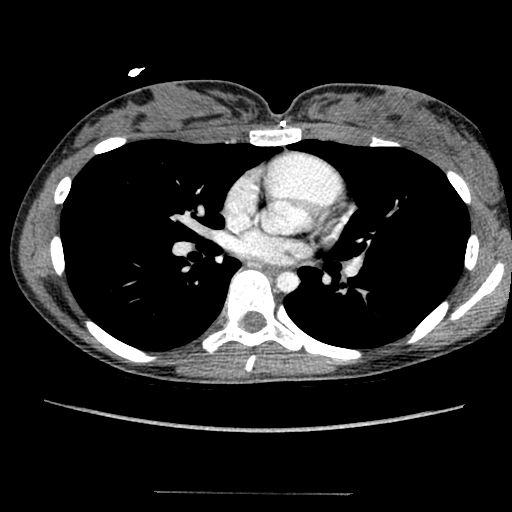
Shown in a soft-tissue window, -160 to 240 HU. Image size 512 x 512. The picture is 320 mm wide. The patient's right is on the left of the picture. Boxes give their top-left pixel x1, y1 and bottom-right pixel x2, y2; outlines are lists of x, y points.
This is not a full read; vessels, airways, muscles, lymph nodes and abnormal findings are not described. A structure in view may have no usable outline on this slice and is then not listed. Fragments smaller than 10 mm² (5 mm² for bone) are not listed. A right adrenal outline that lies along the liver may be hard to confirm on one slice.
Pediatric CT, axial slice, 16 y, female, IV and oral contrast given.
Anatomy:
[{"structure": "vertebral canal", "location": ["x1=241 y1=312 x2=264 y2=331"]},
{"structure": "right lung", "location": ["outline [147, 140, 171, 140, 199, 146, 250, 144, 271, 150, 268, 157, 247, 168, 225, 192, 217, 211, 223, 218, 221, 227, 211, 227, 201, 221, 206, 217, 206, 209, 198, 199, 195, 208, 192, 206, 182, 213, 173, 211, 167, 216, 202, 240, 218, 246, 220, 251, 213, 257, 217, 264, 222, 264, 226, 257, 239, 263, 229, 278, 223, 304, 213, 320, 196, 337, 168, 349, 135, 347, 109, 333, 82, 308, 68, 281, 60, 232, 64, 203, 74, 179, 83, 168, 99, 154] with a hole [204, 182, 206, 184, 196, 196, 193, 192] with a hole [180, 239, 195, 241, 200, 250, 189, 254, 188, 258, 197, 263, 187, 274, 179, 271, 187, 261, 169, 251, 172, 243] with a hole [137, 277, 140, 279, 136, 283, 120, 287]"]},
{"structure": "left lung", "location": ["outline [304, 140, 358, 148, 408, 150, 438, 168, 465, 206, 469, 234, 463, 264, 455, 282, 412, 329, 392, 341, 373, 347, 333, 345, 299, 327, 284, 306, 286, 297, 301, 284, 298, 272, 305, 266, 319, 270, 325, 286, 332, 285, 334, 279, 324, 268, 325, 257, 360, 208, 346, 180, 329, 161, 315, 153, 292, 147] with a hole [396, 197, 400, 201, 400, 208, 392, 216, 383, 220, 382, 218, 393, 205, 393, 200] with a hole [374, 229, 378, 230, 364, 264, 360, 272, 348, 281, 353, 287, 372, 291, 368, 295, 369, 311, 355, 290, 350, 289, 344, 296, 333, 293, 337, 288, 340, 266, 338, 262, 328, 260, 356, 255, 363, 244, 353, 241, 362, 235, 368, 237, 367, 232]"]},
{"structure": "heart", "location": ["outline [291, 151, 320, 158, 336, 171, 345, 191, 347, 212, 338, 237, 326, 251, 307, 261, 285, 265, 258, 259, 244, 251, 228, 229, 224, 207, 230, 189, 244, 174, 279, 154]"]},
{"structure": "esophagus", "location": ["x1=261 y1=264 x2=282 y2=274"]},
{"structure": "right breast", "location": ["outline [198, 79, 232, 82, 256, 92, 267, 104, 266, 119, 256, 124, 113, 133, 73, 151, 65, 146, 68, 133, 105, 103, 146, 86]"]},
{"structure": "left breast", "location": ["outline [344, 83, 402, 88, 427, 95, 455, 110, 481, 133, 495, 156, 503, 180, 501, 199, 494, 204, 484, 202, 449, 157, 425, 145, 336, 123, 298, 121, 291, 116, 292, 105, 301, 93, 320, 86]"]},
{"structure": "bone", "location": ["x1=50 y1=237 x2=64 y2=273", "x1=54 y1=177 x2=70 y2=203", "outline [88, 322, 93, 323, 113, 338, 142, 352, 147, 356, 150, 356, 153, 359, 143, 362, 137, 362, 118, 355, 97, 340, 88, 329]", "outline [113, 137, 123, 138, 125, 141, 121, 145, 107, 151, 100, 153, 96, 153, 94, 151, 94, 148, 100, 142]", "outline [246, 270, 255, 270, 264, 275, 274, 303, 273, 316, 278, 322, 278, 311, 282, 306, 290, 320, 308, 336, 330, 346, 354, 350, 359, 356, 341, 360, 312, 354, 303, 345, 297, 350, 291, 350, 275, 340, 266, 340, 250, 346, 236, 340, 228, 340, 210, 352, 203, 346, 203, 342, 226, 327, 229, 321, 227, 302, 231, 284, 237, 274] with a hole [248, 310, 260, 312, 267, 325, 255, 333, 248, 333, 239, 328, 237, 321]", "x1=245 y1=356 x2=255 y2=371", "x1=250 y1=128 x2=300 y2=145", "x1=371 y1=138 x2=397 y2=145", "outline [444, 302, 447, 304, 447, 309, 439, 322, 424, 336, 414, 342, 411, 342, 410, 339, 419, 324]", "outline [448, 172, 453, 172, 465, 182, 470, 194, 470, 200, 468, 202, 466, 202, 460, 196, 452, 185, 448, 178]", "outline [498, 263, 502, 264, 503, 272, 497, 285, 488, 294, 480, 298, 462, 315, 456, 319, 452, 319, 452, 314, 477, 292]", "x1=465 y1=235 x2=478 y2=269"]},
{"structure": "body surface (skin)", "location": ["outline [201, 79, 223, 80, 244, 86, 276, 110, 284, 109, 306, 90, 323, 84, 356, 82, 400, 86, 432, 96, 466, 117, 482, 133, 496, 156, 504, 180, 503, 196, 510, 213, 510, 298, 498, 325, 465, 347, 390, 373, 356, 379, 246, 385, 178, 383, 133, 375, 97, 360, 64, 337, 31, 305, 12, 271, 12, 229, 26, 191, 58, 143, 100, 105, 141, 86]"]}]